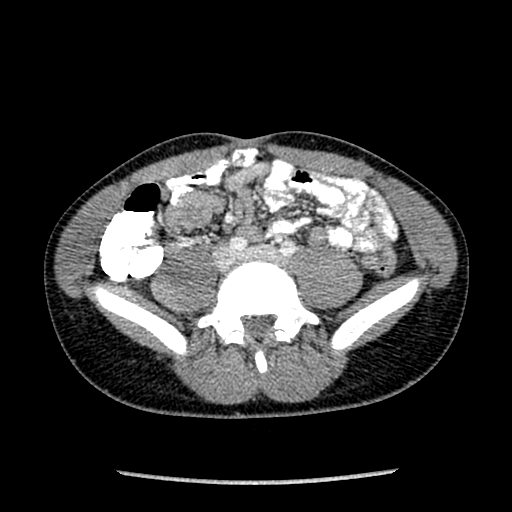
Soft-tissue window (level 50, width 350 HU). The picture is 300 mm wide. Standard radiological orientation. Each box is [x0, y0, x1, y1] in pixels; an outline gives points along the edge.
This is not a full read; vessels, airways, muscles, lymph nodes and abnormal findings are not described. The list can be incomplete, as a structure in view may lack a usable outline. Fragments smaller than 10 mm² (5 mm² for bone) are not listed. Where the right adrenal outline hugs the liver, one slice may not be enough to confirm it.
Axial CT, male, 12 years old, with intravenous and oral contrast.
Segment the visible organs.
Small intestine: outline 233,148 256,148 259,152 255,157 265,163 276,158 314,172 356,177 370,184 385,199 399,226 399,236 391,244 395,258 374,251 310,243 308,235 313,227 332,226 338,222 321,216 316,199 308,195 299,196 271,212 259,194 252,191 253,215 260,224 303,216 312,218 290,233 280,233 262,242 249,239 233,229 223,231 223,213 205,227 176,236 164,235 158,220 165,179 211,166
Large intestine: outline 145,180 151,180 161,186 161,201 155,215 155,229 163,256 157,267 146,277 127,281 115,280 101,266 99,245 123,201 136,185; [359, 254, 396, 277]
Skeleton: outline 99,288 107,290 139,306 171,325 183,337 185,341 184,351 179,353 171,349 143,326 105,308 100,303 96,294; outline 251,263 272,264 284,271 293,281 301,305 317,317 317,322 305,321 285,341 276,337 274,325 277,317 273,313 246,314 240,319 243,327 243,339 240,343 226,342 210,324 201,327 198,323 213,312 225,279 240,266; [256, 352, 267, 371]; outline 411,281 415,281 417,287 413,296 407,302 373,323 349,345 339,349 334,347 332,342 333,337 337,330 347,320 365,307
Outer skin contour: outline 285,131 326,134 361,146 422,183 452,212 467,245 469,280 461,322 444,355 420,380 391,397 349,409 290,417 216,419 164,415 130,407 99,391 77,371 65,354 46,302 44,255 50,234 62,214 108,172 164,140 198,132 251,138